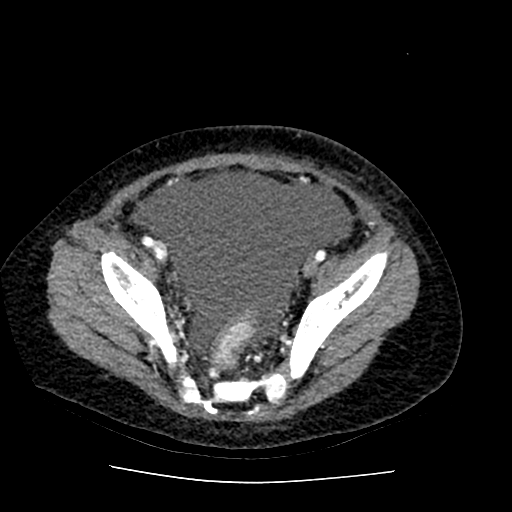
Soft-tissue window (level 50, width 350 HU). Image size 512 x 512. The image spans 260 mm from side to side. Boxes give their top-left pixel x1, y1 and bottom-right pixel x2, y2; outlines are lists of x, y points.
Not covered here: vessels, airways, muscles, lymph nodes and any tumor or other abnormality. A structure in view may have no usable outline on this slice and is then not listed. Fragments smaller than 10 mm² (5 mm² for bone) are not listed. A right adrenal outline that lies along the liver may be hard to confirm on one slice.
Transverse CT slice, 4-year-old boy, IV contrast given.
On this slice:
The large intestine is at outline [250, 306, 257, 311, 259, 321, 253, 335, 242, 350, 238, 369, 227, 373, 215, 370, 210, 365, 209, 361, 210, 352, 215, 341, 229, 323, 242, 310]. Skeleton at outline [109, 252, 113, 252, 121, 258, 157, 290, 162, 302, 168, 333, 175, 348, 175, 361, 170, 362, 166, 359, 153, 336, 115, 300, 110, 292, 101, 267, 102, 256]; outline [275, 374, 282, 376, 285, 381, 284, 390, 279, 397, 270, 399, 267, 394, 267, 386, 264, 383, 259, 384, 244, 399, 225, 399, 222, 401, 212, 401, 210, 404, 216, 410, 215, 413, 210, 413, 196, 402, 187, 401, 184, 398, 186, 391, 189, 389, 184, 384, 184, 380, 188, 377, 193, 381, 195, 389, 200, 398, 210, 402, 216, 394, 214, 387, 218, 383, 240, 381, 259, 382, 266, 380]; outline [377, 253, 384, 253, 386, 259, 382, 273, 371, 293, 335, 325, 317, 348, 303, 373, 298, 377, 292, 377, 290, 374, 292, 344, 310, 302, 337, 287]. Outer skin contour at outline [239, 124, 300, 128, 351, 148, 392, 179, 431, 229, 457, 289, 461, 308, 461, 343, 455, 365, 446, 380, 407, 411, 365, 429, 284, 447, 249, 451, 213, 449, 181, 443, 108, 419, 51, 394, 30, 374, 1, 300, 1, 262, 73, 189, 128, 151, 183, 130].